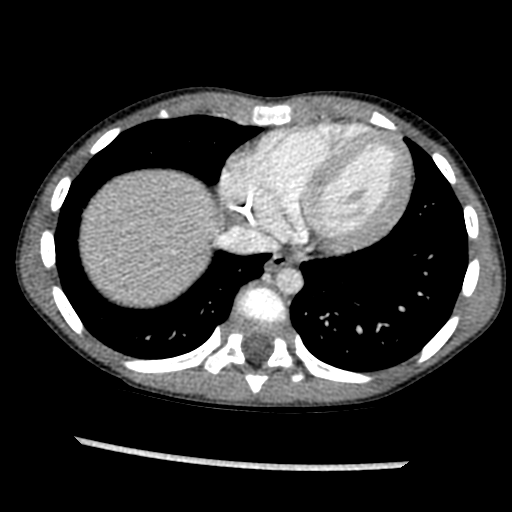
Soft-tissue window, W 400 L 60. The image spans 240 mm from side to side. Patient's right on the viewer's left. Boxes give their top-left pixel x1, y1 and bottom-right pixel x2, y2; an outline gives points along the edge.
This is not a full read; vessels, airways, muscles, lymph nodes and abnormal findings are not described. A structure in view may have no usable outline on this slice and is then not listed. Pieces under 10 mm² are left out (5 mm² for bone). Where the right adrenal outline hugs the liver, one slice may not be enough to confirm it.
Axial CT, male aged 5.
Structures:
The vertebral canal is at x1=242 y1=333 x2=273 y2=362. Right lung: outline [196, 112, 255, 125, 261, 128, 261, 132, 229, 157, 210, 188, 189, 176, 166, 170, 137, 171, 105, 185, 89, 204, 81, 225, 80, 249, 85, 268, 107, 296, 123, 304, 141, 307, 159, 304, 177, 295, 201, 272, 214, 249, 240, 254, 268, 253, 270, 257, 262, 275, 239, 291, 227, 320, 202, 344, 173, 357, 129, 357, 95, 339, 62, 290, 55, 266, 56, 217, 79, 169, 123, 130, 149, 119]. Left lung at outline [408, 140, 431, 158, 461, 207, 467, 234, 467, 266, 461, 287, 446, 321, 413, 355, 376, 370, 354, 371, 337, 367, 315, 356, 292, 324, 290, 306, 304, 286, 300, 266, 310, 260, 341, 257, 362, 250, 392, 230, 408, 205, 416, 179]. Heart: outline [322, 120, 362, 122, 393, 132, 402, 139, 411, 158, 413, 178, 407, 200, 393, 224, 367, 245, 333, 254, 270, 248, 234, 237, 229, 230, 228, 209, 223, 195, 223, 175, 231, 155, 264, 132]. The esophagus is at x1=264 y1=251 x2=292 y2=273. Liver at outline [137, 171, 171, 171, 193, 178, 208, 191, 218, 222, 217, 242, 198, 275, 172, 297, 143, 306, 123, 303, 105, 293, 88, 272, 81, 250, 82, 225, 93, 198, 112, 181]. The bone is at x1=40 y1=231 x2=54 y2=267; x1=51 y1=177 x2=69 y2=210; outline [54, 287, 57, 287, 63, 293, 78, 317, 81, 323, 81, 330, 79, 333, 76, 332, 68, 324, 56, 305, 52, 293]; x1=90 y1=128 x2=119 y2=153; outline [218, 327, 220, 331, 219, 345, 195, 366, 168, 372, 139, 372, 129, 368, 125, 364, 126, 362, 138, 360, 161, 360, 186, 354, 195, 350, 206, 342]; x1=160 y1=110 x2=167 y2=117; outline [234, 333, 241, 334, 242, 336, 240, 348, 244, 356, 244, 361, 240, 364, 231, 361, 223, 366, 217, 373, 212, 373, 207, 370, 205, 368, 205, 364, 208, 358, 223, 348, 228, 342, 229, 336]; x1=240 y1=288 x2=284 y2=321; x1=246 y1=374 x2=267 y2=392; x1=253 y1=106 x2=289 y2=123; x1=267 y1=338 x2=291 y2=367; x1=292 y1=374 x2=302 y2=381; outline [297, 335, 307, 351, 321, 362, 341, 370, 366, 376, 369, 379, 364, 382, 342, 382, 314, 375, 296, 353, 295, 338]; x1=370 y1=112 x2=394 y2=129; outline [453, 317, 457, 317, 458, 320, 450, 336, 435, 353, 427, 359, 420, 361, 419, 360, 422, 355, 424, 347]; x1=433 y1=153 x2=455 y2=183; x1=463 y1=260 x2=479 y2=296; x1=464 y1=206 x2=478 y2=238. Body surface (skin): outline [190, 87, 218, 87, 265, 96, 320, 90, 361, 92, 394, 102, 433, 126, 467, 165, 497, 229, 509, 284, 491, 324, 448, 361, 399, 391, 366, 403, 332, 407, 231, 410, 182, 403, 136, 389, 78, 354, 39, 316, 20, 287, 16, 273, 16, 248, 28, 208, 55, 163, 92, 127, 141, 100].